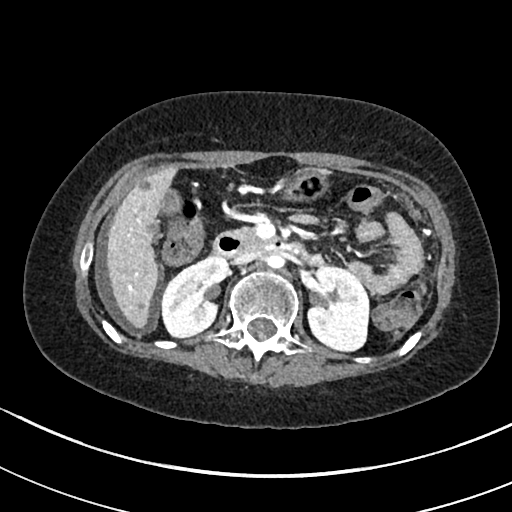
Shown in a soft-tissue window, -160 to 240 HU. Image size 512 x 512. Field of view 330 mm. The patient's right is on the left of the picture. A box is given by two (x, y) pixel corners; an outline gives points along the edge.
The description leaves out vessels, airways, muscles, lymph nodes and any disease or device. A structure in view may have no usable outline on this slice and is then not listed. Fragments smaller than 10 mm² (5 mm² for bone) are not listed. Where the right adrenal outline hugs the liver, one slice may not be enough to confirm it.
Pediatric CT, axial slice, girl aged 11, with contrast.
Structures:
Liver: outline (169, 168) (175, 168) (176, 172) (161, 192) (155, 215) (157, 228) (152, 250) (156, 285) (148, 301) (147, 322) (139, 329) (123, 312) (112, 287) (107, 263) (108, 235) (114, 215) (129, 192) (147, 177)
Gallbladder: (161, 188)-(180, 215)
Large intestine: (162, 198)-(203, 267); (346, 184)-(383, 213); (371, 289)-(422, 331)
Right kidney: outline (209, 257) (222, 258) (228, 264) (223, 277) (203, 292) (203, 296) (217, 306) (215, 318) (206, 329) (195, 335) (184, 338) (174, 337) (168, 332) (162, 316) (164, 291) (178, 273)
Duodenum: (211, 229)-(241, 258); outline (279, 241) (287, 243) (293, 241) (300, 242) (305, 247) (309, 257) (307, 259) (304, 259) (301, 251) (296, 247) (291, 250) (266, 249) (267, 246)
Pancreas: outline (250, 227) (255, 227) (256, 234) (259, 238) (267, 239) (273, 235) (276, 235) (279, 239) (273, 243) (265, 245) (264, 248) (261, 250) (248, 252) (242, 247) (242, 237) (243, 234)
Spinal canal: (249, 319)-(274, 340)
Stomach: (282, 172)-(328, 203)
Small intestine: (289, 214)-(318, 224); (308, 254)-(323, 266); outline (389, 212) (397, 212) (414, 232) (421, 243) (425, 259) (423, 268) (412, 275) (405, 284) (384, 294) (376, 295) (364, 285) (348, 266) (351, 262) (358, 261) (371, 266) (374, 274) (384, 275) (388, 273) (388, 266) (396, 263) (398, 250) (390, 238) (390, 229) (385, 218); (356, 220)-(384, 242)
Left kidney: outline (322, 266) (347, 270) (367, 293) (368, 329) (365, 342) (359, 349) (345, 351) (329, 347) (319, 341) (309, 328) (307, 320) (309, 308) (313, 306) (325, 308) (338, 296) (336, 290) (328, 291) (317, 279) (316, 270)
Bones: (80, 245)-(93, 269); (102, 321)-(121, 342); (156, 342)-(175, 348); outline (259, 272) (280, 276) (292, 286) (298, 303) (289, 333) (300, 344) (307, 346) (306, 348) (289, 354) (283, 350) (276, 352) (269, 349) (257, 360) (247, 344) (238, 349) (213, 340) (213, 334) (229, 330) (234, 323) (229, 303) (235, 286) (247, 276) with a hole (256, 317) (271, 319) (278, 329) (277, 332) (262, 342) (255, 340) (247, 331) (247, 324); (356, 358)-(369, 361); (399, 333)-(420, 354)
Skin surface: outline (228, 90) (319, 94) (370, 102) (415, 121) (447, 149) (465, 177) (483, 220) (499, 288) (499, 325) (495, 344) (487, 361) (470, 379) (423, 403) (364, 421) (301, 429) (244, 429) (151, 413) (94, 391) (70, 378) (46, 358) (26, 322) (23, 283) (34, 232) (58, 187) (106, 133) (135, 112) (178, 96)